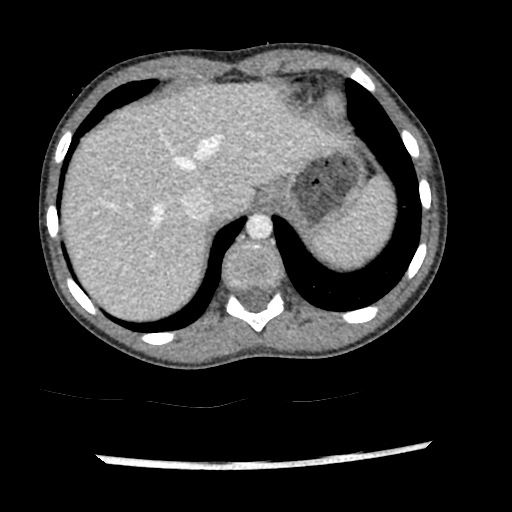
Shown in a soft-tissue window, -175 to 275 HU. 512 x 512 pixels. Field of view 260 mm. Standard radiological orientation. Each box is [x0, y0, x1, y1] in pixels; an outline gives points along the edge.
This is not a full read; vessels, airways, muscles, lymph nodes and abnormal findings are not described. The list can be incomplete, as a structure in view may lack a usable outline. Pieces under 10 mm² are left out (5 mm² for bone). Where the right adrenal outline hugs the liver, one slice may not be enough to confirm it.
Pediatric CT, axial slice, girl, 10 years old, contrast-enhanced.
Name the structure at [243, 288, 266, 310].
Spinal canal.
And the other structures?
- Liver: outline 246,83 276,85 281,99 298,116 327,132 347,133 354,146 318,151 299,162 282,183 270,181 260,184 252,195 249,210 234,219 213,215 212,192 203,187 192,187 183,196 181,206 192,220 207,227 200,281 195,291 183,306 155,319 136,321 114,315 81,282 64,238 62,198 78,144 107,115 124,106 161,100 209,84; about 97.7 cm² on this slice
- Right lung: outline 142,80 155,81 155,84 136,99 128,101 105,113 96,123 77,138 76,143 72,151 70,152 70,148 77,130 98,103 107,94 120,86 129,82 140,82; outline 240,219 243,220 243,224 221,258 219,280 209,302 196,319 176,329 162,329 159,331 137,331 122,324 126,322 133,324 158,322 177,314 185,308 198,293 204,281 208,271 210,253 217,234 229,224; about 9.2 cm² on this slice
- Right adrenal gland: [202, 244, 209, 275]
- Esophagus: [254, 184, 280, 212]; about 1.6 cm² on this slice
- Left lung: outline 347,80 356,82 377,101 397,131 413,165 421,216 417,246 398,281 371,303 338,311 311,303 294,286 278,248 273,218 276,216 284,220 305,251 334,274 353,274 367,268 392,241 400,211 406,206 400,202 389,173 350,120; about 26.0 cm² on this slice
- Heart: outline 306,72 332,72 340,77 345,93 346,111 346,126 342,131 335,132 317,125 297,113 283,98 281,93 282,81 288,76; about 7.8 cm² on this slice
- Stomach: outline 325,151 357,152 363,161 366,178 358,194 341,213 305,238 281,212 283,189 298,165; about 13.1 cm² on this slice
- Spleen: outline 381,173 389,178 397,202 396,218 389,239 363,267 336,271 326,266 311,253 311,239 339,217 356,200 367,183; about 13.0 cm² on this slice
- Skeleton: [46, 206, 58, 236]; [55, 132, 70, 161]; outline 69,279 77,285 92,303 95,310 94,313 91,313 82,307 72,295 67,285 67,281; [142, 333, 173, 344]; outline 277,294 283,302 283,309 279,314 268,320 259,331 254,329 246,321 233,316 227,311 227,305 231,297 235,298 246,311 258,313 266,309 267,305; [343, 307, 377, 323]; [351, 68, 374, 90]; [402, 130, 418, 156]; [408, 244, 426, 277]; [419, 180, 431, 207]
- Outer skin contour: outline 285,42 323,44 358,56 386,81 427,132 441,166 447,209 443,252 431,283 416,305 388,331 360,347 328,357 253,357 211,367 184,369 150,363 112,346 69,312 54,288 44,257 39,224 40,186 46,153 58,125 86,86 109,68 131,58 170,50 234,50